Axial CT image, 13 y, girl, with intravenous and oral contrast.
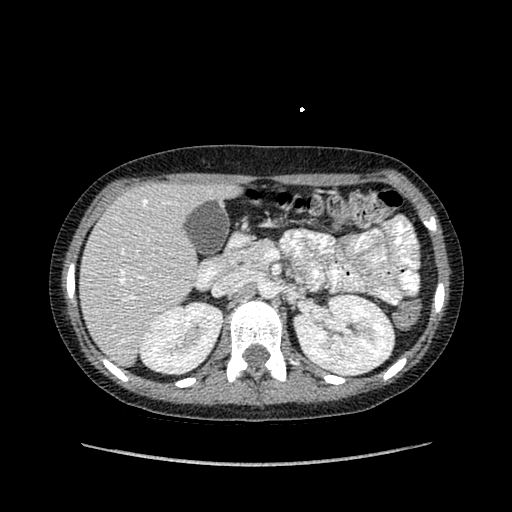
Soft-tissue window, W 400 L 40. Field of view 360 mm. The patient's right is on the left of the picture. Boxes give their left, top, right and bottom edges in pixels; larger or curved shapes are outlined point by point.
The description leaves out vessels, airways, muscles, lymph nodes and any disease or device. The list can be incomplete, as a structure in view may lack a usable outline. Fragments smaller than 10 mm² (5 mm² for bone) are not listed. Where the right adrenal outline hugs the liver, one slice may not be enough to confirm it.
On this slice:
Liver at outline (151, 183) (223, 184) (243, 189) (232, 197) (201, 199) (184, 213) (181, 233) (196, 258) (191, 287) (183, 299) (149, 321) (138, 340) (134, 361) (130, 365) (122, 365) (103, 352) (86, 325) (79, 296) (80, 267) (90, 233) (109, 205) (127, 190). Right kidney: outline (194, 302) (210, 304) (222, 313) (219, 333) (207, 356) (196, 367) (184, 373) (162, 373) (149, 368) (140, 356) (140, 344) (148, 326) (167, 310). The gallbladder is at left=183, top=199, right=228, bottom=254. The duodenum is at outline (235, 232) (244, 232) (252, 234) (256, 237) (232, 254) (228, 263) (217, 275) (209, 288) (205, 291) (198, 290) (194, 286) (194, 280) (200, 264) (208, 258) (219, 255) (226, 248) (230, 237). Pancreas: left=230, top=239, right=275, bottom=271. Spinal canal: left=243, top=345, right=268, bottom=365. The large intestine is at left=245, top=188, right=263, bottom=203; outline (382, 188) (393, 188) (398, 191) (404, 199) (404, 204) (384, 219) (366, 228) (349, 225) (339, 231) (334, 231) (330, 228) (333, 221) (328, 215) (293, 214) (277, 207) (273, 202) (273, 194) (277, 190) (286, 190) (303, 196) (320, 194) (327, 197) (331, 194) (345, 196) (354, 190) (367, 192); left=391, top=299, right=421, bottom=330. Small intestine at outline (398, 213) (409, 220) (418, 239) (420, 283) (416, 295) (406, 295) (396, 305) (364, 293) (306, 289) (294, 281) (292, 269) (279, 250) (280, 237) (291, 228) (325, 232) (338, 239) (368, 230). The left kidney is at outline (342, 294) (360, 296) (374, 303) (393, 329) (393, 347) (388, 356) (376, 367) (354, 375) (339, 375) (313, 363) (300, 345) (293, 322) (296, 315) (304, 313) (313, 317) (327, 333) (337, 334) (341, 328) (330, 311) (329, 301). Bones: left=66, top=265, right=74, bottom=297; outline (105, 359) (120, 369) (127, 377) (127, 380) (123, 381) (113, 374) (104, 365) (103, 361); left=176, top=377, right=195, bottom=387; outline (251, 301) (263, 302) (273, 308) (280, 319) (282, 328) (279, 347) (285, 364) (284, 381) (277, 379) (266, 367) (265, 363) (269, 359) (270, 353) (264, 345) (258, 342) (251, 343) (241, 355) (247, 364) (246, 368) (240, 370) (233, 381) (228, 380) (227, 369) (231, 359) (232, 343) (231, 316) (238, 307); left=324, top=375, right=344, bottom=384; outline (403, 358) (405, 359) (404, 365) (391, 377) (385, 379) (383, 376) (384, 374) (396, 362); left=424, top=217, right=435, bottom=230; left=434, top=284, right=444, bottom=311. Skin surface at outline (211, 144) (331, 146) (376, 152) (407, 165) (435, 193) (459, 242) (463, 290) (449, 340) (434, 363) (410, 387) (370, 409) (347, 415) (254, 423) (207, 421) (159, 415) (127, 405) (101, 389) (81, 369) (56, 327) (48, 288) (52, 251) (66, 216) (91, 184) (121, 164) (165, 150).